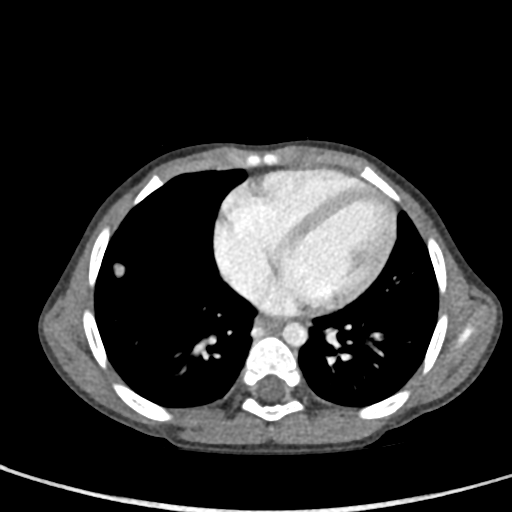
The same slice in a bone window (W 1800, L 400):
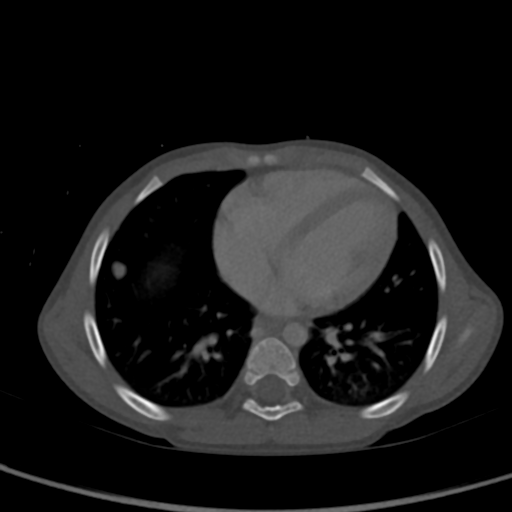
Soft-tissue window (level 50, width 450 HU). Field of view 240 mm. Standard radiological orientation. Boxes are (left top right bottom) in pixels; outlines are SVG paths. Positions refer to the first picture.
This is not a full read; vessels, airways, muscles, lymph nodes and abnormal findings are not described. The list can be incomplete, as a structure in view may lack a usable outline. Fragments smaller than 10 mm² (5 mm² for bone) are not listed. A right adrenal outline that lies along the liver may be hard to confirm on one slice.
Transverse CT slice, girl aged 3, contrast given.
Outlined structures:
| Organ or tissue | Where |
|---|---|
| Right lung | outline M231 169L243 170L246 177L219 206L213 225V257L222 280L255 310L249 334L251 344L243 366L224 395L202 405L167 407L137 393L110 363L96 323V280L113 234L133 207L180 174Z with a hole M211 335L216 337V342L206 347L209 357L205 360L193 350Z |
| Heart | outline M311 167L346 172L383 192L393 205L395 240L373 281L344 306L309 318L270 315L259 310L222 275L214 252L218 213L225 198L255 176Z |
| Esophagus | (256 317 284 330) |
| Spinal canal | (258 376 284 402) |
| Left lung | outline M400 213L407 215L425 245L437 284V314L427 348L410 377L383 399L365 405L330 401L317 394L306 380L298 360L300 350L310 338L316 318L333 314L354 302L380 275L398 237Z with a hole M330 326L339 330L343 349L353 355L351 360H338L332 367L326 363L325 356L335 351L324 340L321 331Z with a hole M372 331L384 334L381 341L374 343L382 356L364 343Z |
| Bones | outline M87 311L93 317L104 349V367L95 358L86 336L83 325V317Z; outline M105 229L108 230L109 234L107 244L103 252L95 279L93 283L90 284V256L95 241L102 231Z; outline M115 385H121L142 398L162 408L169 415V418L166 420H155L139 413L129 406L120 397L114 387Z; outline M154 176H157L162 183L142 199L137 202H134L139 193Z; outline M248 399H252L261 407L276 405L283 406L289 402L296 401L301 404L302 408L287 413L279 419L267 420L243 407L244 402Z; (244 337 299 386); (247 156 259 164); (264 154 276 163); outline M401 392H407L408 396L405 401L392 413L377 418H363L360 415L361 411L365 408L381 402Z; outline M366 167H368L383 180L395 192L399 199L396 200L390 197L376 185L363 177L361 174Z; outline M443 316L446 317L447 324L441 347L432 366L426 372H424L425 359L428 347L436 326Z; outline M430 239H432L437 244L444 260L446 274V285L444 291L440 289L436 273L434 270V266L430 257L428 248V242Z |
| Skin surface | outline M292 140H323L366 152L400 174L427 199L467 263L493 293L501 310L497 341L479 374L447 403L366 447L307 455H232L190 451L127 427L87 403L52 366L42 346L39 326L48 298L104 201L149 162L175 150L216 142L261 145Z |